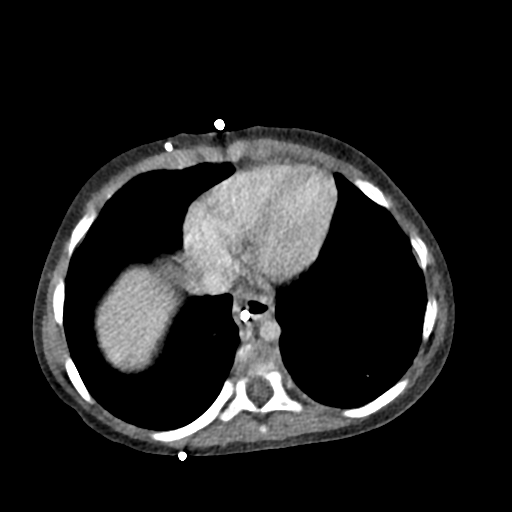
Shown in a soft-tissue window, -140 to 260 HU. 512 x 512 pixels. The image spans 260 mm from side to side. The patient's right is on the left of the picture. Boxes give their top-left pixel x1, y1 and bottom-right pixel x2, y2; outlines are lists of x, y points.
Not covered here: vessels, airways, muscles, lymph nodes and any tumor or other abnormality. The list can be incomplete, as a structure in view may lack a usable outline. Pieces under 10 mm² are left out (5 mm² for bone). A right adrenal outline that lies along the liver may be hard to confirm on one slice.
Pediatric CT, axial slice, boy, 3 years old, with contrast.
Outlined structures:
| Organ or tissue | Where |
|---|---|
| Right lung | outline [203, 163, 228, 163, 233, 170, 189, 204, 176, 249, 160, 253, 149, 261, 126, 265, 101, 294, 93, 310, 96, 345, 104, 360, 119, 372, 137, 374, 157, 361, 174, 321, 188, 299, 221, 294, 229, 294, 232, 298, 231, 316, 238, 329, 239, 342, 219, 393, 189, 423, 171, 429, 149, 429, 109, 412, 92, 396, 82, 380, 64, 330, 66, 275, 75, 250, 102, 208, 127, 182, 146, 172, 182, 170] |
| Liver | outline [180, 252, 193, 278, 184, 286, 179, 307, 161, 343, 141, 370, 132, 373, 118, 370, 105, 358, 96, 335, 95, 316, 100, 302, 127, 267] |
| Heart | outline [275, 160, 312, 162, 323, 166, 333, 178, 335, 206, 315, 258, 299, 273, 272, 285, 238, 283, 219, 294, 206, 293, 190, 270, 184, 252, 183, 232, 188, 208, 223, 180] |
| Esophagus | x1=236 y1=297 x2=270 y2=329 |
| Spinal canal | x1=246 y1=376 x2=273 y2=405 |
| Left lung | outline [336, 175, 342, 176, 389, 213, 408, 242, 425, 290, 421, 335, 410, 364, 383, 392, 351, 407, 322, 403, 298, 385, 282, 357, 282, 326, 276, 317, 278, 293, 303, 277, 324, 248, 338, 206] |
| Skeleton | x1=53 y1=282 x2=63 y2=322; x1=66 y1=359 x2=89 y2=399; x1=68 y1=216 x2=93 y2=251; outline [226, 382, 229, 382, 231, 384, 233, 390, 219, 409, 216, 416, 210, 422, 189, 435, 179, 439, 165, 441, 154, 437, 155, 434, 169, 432, 182, 428, 196, 420, 213, 404, 222, 391]; outline [237, 384, 245, 388, 245, 394, 255, 407, 255, 410, 241, 409, 229, 419, 224, 420, 221, 416, 229, 408, 236, 397, 235, 388]; outline [270, 372, 277, 372, 279, 374, 280, 383, 283, 391, 290, 400, 297, 403, 300, 406, 299, 410, 261, 410, 274, 394, 272, 385, 264, 375, 265, 373, 267, 374]; outline [400, 382, 405, 382, 403, 389, 393, 399, 375, 411, 359, 417, 352, 417, 345, 413, 349, 410, 354, 410, 366, 406]; x1=357 y1=181 x2=387 y2=205; x1=412 y1=238 x2=426 y2=266; x1=424 y1=302 x2=436 y2=336 |
| Outer skin contour | outline [218, 126, 302, 128, 337, 138, 378, 165, 431, 230, 447, 264, 453, 288, 451, 345, 431, 385, 391, 421, 337, 440, 234, 454, 179, 457, 141, 451, 105, 437, 64, 402, 46, 379, 34, 347, 34, 301, 56, 232, 79, 189, 102, 165, 130, 148] |